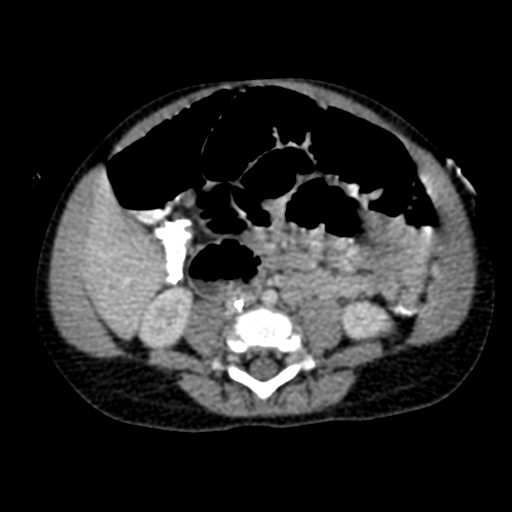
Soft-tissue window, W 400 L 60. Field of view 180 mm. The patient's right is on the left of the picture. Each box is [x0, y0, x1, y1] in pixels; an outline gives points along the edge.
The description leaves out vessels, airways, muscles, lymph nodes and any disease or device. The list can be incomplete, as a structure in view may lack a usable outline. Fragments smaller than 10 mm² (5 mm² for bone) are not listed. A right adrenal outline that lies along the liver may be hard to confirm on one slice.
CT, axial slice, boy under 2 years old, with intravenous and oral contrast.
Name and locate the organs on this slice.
- Liver: outline 100,170 117,208 141,226 163,254 163,281 143,308 129,339 116,334 100,316 84,280 86,223
- Large bowel: outline 224,87 237,91 201,148 200,166 206,184 201,190 185,193 175,205 175,209 192,222 194,231 185,255 183,277 171,284 167,279 167,257 163,246 143,224 120,207 105,163 114,151 155,122 196,98; [389, 305, 417, 316]
- Right kidney: outline 174,287 184,287 192,295 183,331 178,339 167,347 150,347 140,336 139,329 143,314 154,298 165,290
- Small bowel: outline 256,84 285,86 314,96 380,124 403,141 433,201 437,218 431,265 417,303 409,306 389,303 380,295 364,294 334,299 308,297 297,305 286,303 280,295 280,272 296,265 295,254 265,253 234,234 211,236 183,206 182,200 186,195 202,192 208,184 202,156 210,134 237,94 243,88
- Duodenum: outline 222,237 240,238 265,256 293,255 295,263 269,271 260,292 252,299 206,299 191,288 186,266 200,247
- Left kidney: outline 354,302 369,302 382,308 390,318 391,330 384,335 365,339 354,339 348,336 342,327 340,315 342,310 347,305
- Bone: outline 216,358 219,359 223,366 235,367 260,382 266,382 277,376 289,366 293,364 302,363 308,358 310,358 314,364 312,367 309,368 303,366 300,367 294,376 280,384 268,396 262,398 249,386 232,378 226,368 220,370 212,369 211,362; outline 261,308 281,314 288,319 291,325 291,332 287,337 289,339 292,335 299,336 299,347 297,349 293,351 282,351 275,346 250,345 245,350 237,352 230,347 228,340 241,339 236,333 235,327 238,318 243,314
- Body surface (skin): outline 285,77 332,82 380,102 404,118 451,159 472,187 491,251 495,278 491,326 475,366 464,381 439,402 422,409 365,421 186,432 133,425 105,415 85,401 61,375 44,347 36,323 36,265 48,222 62,191 98,143 124,118 151,100 194,84